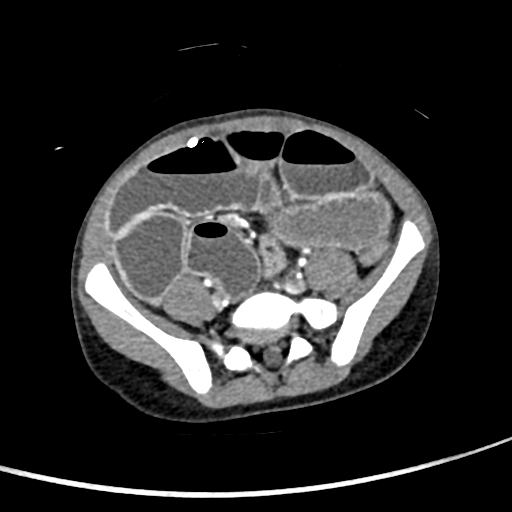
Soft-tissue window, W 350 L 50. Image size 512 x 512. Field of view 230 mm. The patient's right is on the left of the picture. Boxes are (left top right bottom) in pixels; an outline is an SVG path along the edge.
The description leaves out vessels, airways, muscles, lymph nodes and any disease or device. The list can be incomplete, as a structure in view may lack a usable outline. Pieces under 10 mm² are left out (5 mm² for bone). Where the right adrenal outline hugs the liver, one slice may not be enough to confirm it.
CT, axial slice, 5-year-old girl, with contrast.
Structures:
- Small intestine: outline M302 127L315 128L334 136L364 160L373 175V189L391 204V218L384 234L361 248L294 246L279 239L256 209H217L205 217L232 227L258 258L259 281L250 294L237 303H230L210 278L191 273L180 276L156 303L143 299L128 287L116 264L105 230V218L114 189L132 167L205 134L219 136L237 129L287 131Z
- Large intestine: (258 235 287 279); outline M384 236L387 238L388 242L387 249L384 254L373 264L368 266L362 265L359 259L361 252L378 242Z
- Skeleton: outline M100 263L106 267L123 296L149 322L168 335L199 344L211 377V385L206 392L199 393L190 385L174 358L153 338L103 306L87 292L85 283L88 274L94 266Z; (224 346 251 369); outline M261 293L274 294L297 304L314 299L324 300L334 305L336 318L325 327L316 328L298 311L293 312L286 323L277 328L237 326L233 322L234 313L247 299Z; (288 337 311 361); outline M407 221L416 227L424 246L411 257L378 299L363 327L352 358L347 363L338 365L331 358L332 346L342 326L345 313L383 275L395 253L403 226Z
- Outer skin contour: outline M248 109L282 110L352 134L383 153L413 182L431 210L438 235L439 279L431 321L420 346L402 368L376 385L346 397L302 409L216 424H184L157 419L137 411L114 394L95 376L83 356L74 322L70 287L76 237L103 183L147 140L181 122Z